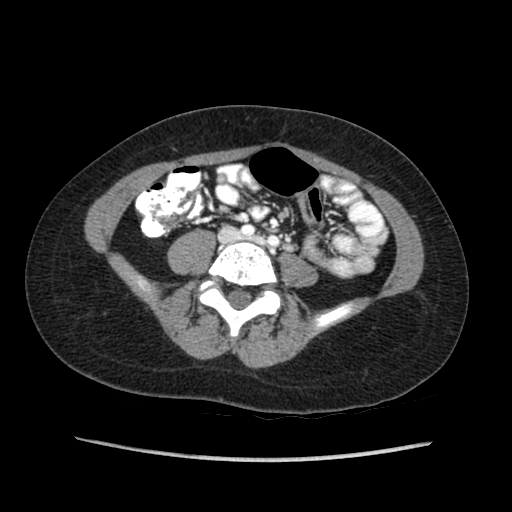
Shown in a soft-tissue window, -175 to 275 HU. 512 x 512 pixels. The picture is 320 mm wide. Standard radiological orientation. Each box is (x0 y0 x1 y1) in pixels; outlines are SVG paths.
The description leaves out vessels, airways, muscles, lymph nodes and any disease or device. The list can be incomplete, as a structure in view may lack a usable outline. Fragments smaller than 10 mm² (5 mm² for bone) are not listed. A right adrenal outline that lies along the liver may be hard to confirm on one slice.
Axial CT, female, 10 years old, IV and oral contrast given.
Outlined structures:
- Small intestine: (215 163 258 207); (247 204 270 222); outline M323 173L357 186L362 196L375 205L383 217L388 228L387 238L379 246L375 268L370 273L357 274L350 278L339 277L300 254L304 239L309 234L317 237L315 244L327 257L337 255L331 245L334 234L351 238L357 236L354 226L348 220V208L334 202L323 190L320 182Z
- Large intestine: outline M186 164L198 166L201 170L199 189L204 202L203 211L196 218L161 237H146L140 229L141 216L135 208L137 196L154 182L158 180L163 182L168 172L174 167Z; outline M275 144L285 146L318 168L319 191L324 210L323 225L320 229L312 228L303 222L299 201L296 198H284L271 193L261 187L251 176L247 167L250 156L257 150Z
- Bones: outline M212 288H215L235 310H242L246 308L258 298L262 297L266 291H272L279 297V306L274 313H259L246 320L240 326L237 335L233 336L230 334L229 324L222 315L214 307L201 302L199 298L204 292Z; (200 281 213 289); (209 242 275 285); outline M342 306H348L350 308L349 311L341 317L325 325H317V318L323 314H326Z
- Skin surface: outline M233 104L309 110L361 126L404 154L437 194L463 250L469 284L467 311L459 338L446 361L410 392L373 407L304 416L261 413L201 400L146 397L118 391L84 377L64 363L41 337L28 308L24 276L34 230L53 198L90 163L143 128L183 112Z